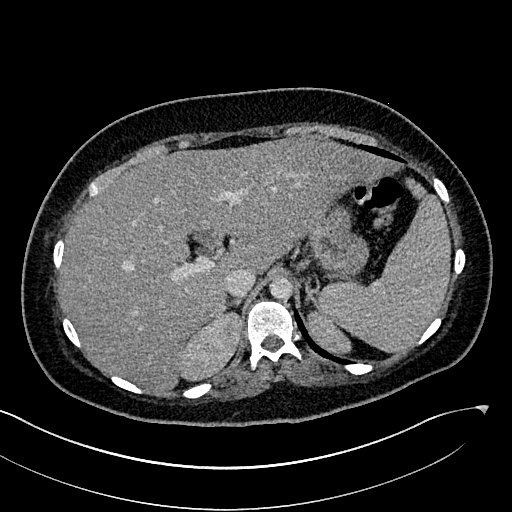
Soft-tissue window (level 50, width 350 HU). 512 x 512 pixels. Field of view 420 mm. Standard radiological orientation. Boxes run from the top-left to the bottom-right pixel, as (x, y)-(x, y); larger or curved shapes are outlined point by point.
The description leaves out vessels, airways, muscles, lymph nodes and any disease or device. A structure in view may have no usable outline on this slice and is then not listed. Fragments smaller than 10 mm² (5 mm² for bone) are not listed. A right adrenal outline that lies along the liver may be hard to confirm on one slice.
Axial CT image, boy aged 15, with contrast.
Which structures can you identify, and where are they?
Spinal canal: (262, 335)-(283, 351). The left lung is at (369, 149)-(389, 156). Liver at outline (305, 134) (325, 136) (402, 162) (403, 167) (364, 181) (343, 193) (294, 247) (263, 273) (257, 275) (247, 267) (232, 270) (223, 284) (224, 309) (187, 340) (178, 359) (178, 383) (171, 389) (142, 389) (99, 368) (85, 354) (58, 295) (63, 255) (77, 211) (116, 177) (154, 158) (183, 150) (222, 150) with a hole (205, 226) (212, 227) (217, 235) (212, 249) (190, 235) (193, 230). Gallbladder at (191, 227)-(216, 248). The spleen is at outline (405, 177) (418, 181) (436, 196) (441, 205) (450, 242) (450, 271) (443, 301) (433, 320) (411, 346) (391, 353) (367, 343) (320, 313) (316, 298) (328, 284) (345, 281) (369, 284) (380, 276) (418, 208). Stomach at outline (335, 203) (344, 207) (351, 222) (351, 231) (362, 238) (368, 247) (367, 261) (362, 270) (354, 275) (339, 274) (327, 270) (315, 259) (310, 247) (309, 229). Large intestine: (352, 175)-(404, 234). Right adrenal gland at (227, 298)-(241, 306). Left adrenal gland: (304, 286)-(314, 306). Right kidney: outline (227, 312) (235, 312) (241, 319) (240, 338) (232, 356) (220, 370) (206, 378) (199, 380) (183, 378) (179, 371) (180, 359) (189, 340) (206, 324). Left kidney at outline (311, 311) (315, 311) (325, 317) (348, 337) (352, 347) (349, 352) (344, 354) (334, 353) (320, 346) (313, 339) (306, 325) (306, 316). Bones: (54, 242)-(63, 266); outline (66, 319) (69, 321) (75, 330) (79, 342) (78, 346) (68, 337) (64, 330) (63, 324) (64, 320); (92, 185)-(96, 192); outline (114, 376) (133, 384) (140, 392) (137, 393) (120, 387) (112, 380); (184, 384)-(210, 397); outline (261, 302) (277, 303) (283, 306) (288, 312) (292, 326) (290, 339) (297, 349) (300, 355) (299, 357) (285, 351) (274, 361) (263, 354) (255, 363) (255, 366) (252, 365) (250, 360) (252, 349) (248, 337) (248, 317) (252, 308) with a hole (269, 333) (276, 333) (284, 341) (284, 344) (275, 352) (269, 352) (263, 349) (259, 344) (263, 337); (346, 363)-(371, 374); outline (436, 319) (439, 319) (440, 321) (436, 330) (420, 343) (419, 342) (421, 337); outline (435, 180) (438, 180) (445, 188) (447, 193) (446, 201) (442, 199) (436, 191) (434, 186); (455, 250)-(464, 273). The skin surface is at outline (272, 88) (329, 88) (380, 102) (420, 128) (456, 165) (473, 191) (485, 219) (493, 259) (487, 310) (469, 350) (450, 367) (390, 395) (295, 423) (245, 424) (239, 427) (149, 423) (105, 411) (64, 392) (48, 378) (32, 352) (24, 328) (21, 302) (22, 269) (30, 232) (46, 194) (64, 165) (97, 132) (138, 110) (182, 98).